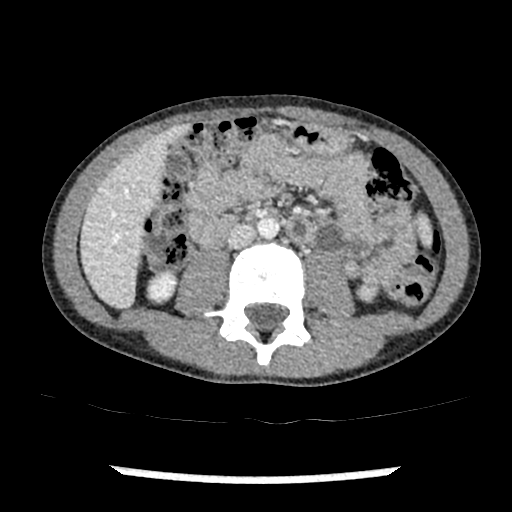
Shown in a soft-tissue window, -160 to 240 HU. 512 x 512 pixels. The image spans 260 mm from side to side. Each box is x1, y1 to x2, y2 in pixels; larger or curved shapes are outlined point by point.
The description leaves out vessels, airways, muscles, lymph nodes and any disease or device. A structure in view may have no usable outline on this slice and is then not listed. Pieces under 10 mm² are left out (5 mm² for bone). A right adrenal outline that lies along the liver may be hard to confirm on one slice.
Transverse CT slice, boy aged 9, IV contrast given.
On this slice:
- Liver: outline [186, 123, 187, 127, 165, 147, 161, 157, 159, 192, 141, 228, 133, 300, 126, 308, 114, 307, 94, 291, 83, 268, 80, 236, 86, 209, 104, 178, 123, 158, 154, 136]
- Gallbladder: x1=163 y1=149 x2=190 y2=180
- Spleen: x1=416 y1=210 x2=432 y2=249
- Stomach: x1=288 y1=124 x2=347 y2=153
- Small intestine: outline [266, 133, 275, 134, 289, 151, 298, 155, 314, 154, 331, 160, 350, 151, 362, 153, 368, 164, 362, 183, 362, 200, 364, 210, 371, 218, 377, 219, 388, 207, 411, 207, 416, 247, 409, 262, 386, 287, 367, 283, 358, 277, 350, 278, 345, 268, 346, 257, 315, 251, 289, 235, 286, 222, 291, 214, 311, 221, 337, 220, 339, 216, 332, 201, 309, 187, 286, 181, 278, 183, 279, 193, 275, 197, 242, 200, 226, 210, 238, 219, 230, 227, 222, 246, 200, 246, 191, 240, 186, 195, 192, 188, 196, 168, 204, 164, 224, 171, 233, 170, 237, 166, 239, 148, 250, 146]
- Large intestine: outline [162, 176, 184, 185, 184, 210, 190, 250, 184, 265, 178, 271, 169, 269, 154, 271, 143, 250, 144, 221, 158, 200]; outline [244, 115, 257, 117, 262, 131, 253, 142, 237, 148, 235, 161, 229, 166, 216, 166, 199, 162, 189, 151, 173, 146, 174, 142, 194, 122]; x1=364 y1=145 x2=414 y2=217; outline [435, 227, 440, 233, 441, 241, 439, 263, 433, 285, 429, 295, 423, 302, 412, 306, 405, 305, 390, 294, 388, 290, 389, 286, 397, 275, 411, 263, 417, 253, 425, 252, 431, 248]
- Right kidney: x1=147 y1=272 x2=175 y2=303
- Left kidney: x1=357 y1=285 x2=378 y2=301
- Bones: outline [270, 243, 291, 250, 300, 261, 304, 288, 302, 323, 310, 337, 300, 346, 278, 346, 264, 365, 258, 363, 257, 350, 249, 342, 242, 339, 229, 341, 220, 333, 224, 322, 222, 316, 205, 314, 226, 307, 230, 295, 230, 272, 237, 256, 247, 248] with a hole [254, 302, 280, 303, 290, 311, 283, 322, 285, 329, 270, 344, 258, 343, 244, 328, 248, 319, 243, 309]
- Skin surface: outline [259, 94, 308, 96, 359, 108, 384, 118, 423, 143, 460, 187, 473, 214, 479, 237, 477, 281, 459, 317, 418, 351, 379, 371, 329, 385, 219, 383, 157, 367, 105, 347, 75, 328, 57, 307, 44, 276, 44, 231, 59, 191, 79, 163, 110, 135, 158, 110, 208, 97]